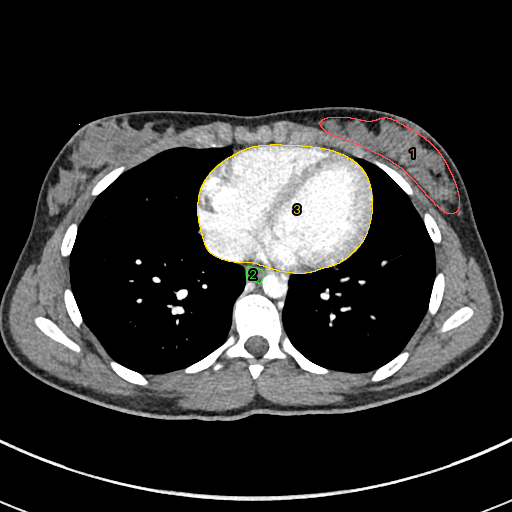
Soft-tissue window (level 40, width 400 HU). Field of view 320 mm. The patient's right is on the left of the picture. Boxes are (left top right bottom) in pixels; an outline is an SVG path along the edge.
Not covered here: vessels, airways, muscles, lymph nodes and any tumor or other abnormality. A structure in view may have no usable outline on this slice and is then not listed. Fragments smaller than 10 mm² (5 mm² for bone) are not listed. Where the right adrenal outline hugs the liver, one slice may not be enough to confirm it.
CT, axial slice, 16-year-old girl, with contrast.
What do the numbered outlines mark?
1: left breast
2: esophagus
3: heart
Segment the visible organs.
- Spinal canal: outline M253 336L263 337L268 344L267 351L260 356L251 354L245 348L244 345L246 341Z
- Right lung: outline M174 148L228 150L202 178L193 208L197 233L205 250L214 258L240 266L245 282L231 306V322L219 346L185 367L143 373L119 363L87 325L72 290L70 255L78 229L95 200L124 173Z with a hole M153 275L162 281L155 284L151 280Z with a hole M181 287L188 290V295L179 302L173 292Z with a hole M167 303L182 305L186 310L177 325L176 317L165 306Z
- Left lung: outline M362 161L382 170L409 199L433 245L435 274L425 313L403 348L374 369L343 371L319 365L302 354L292 344L284 328L282 312L291 278L338 270L366 240L374 220V191Z with a hole M344 275H349L350 279L341 284L338 280Z with a hole M326 287L330 288V298L323 302L319 293Z with a hole M342 305H350L352 309L341 312L339 308Z with a hole M331 311L336 318L330 327L327 324Z
- Heart: outline M270 144L333 150L352 159L365 172L372 195L369 227L360 245L339 263L311 272L293 273L252 262L221 259L206 248L197 215L198 195L204 180L218 164L233 154L252 146Z
- Esophagus: outline M247 266L256 267L263 271L264 274L260 283L254 281H247Z
- Right breast: outline M103 118L156 122L172 126L176 130L107 165L72 204L63 211L50 215L46 207L47 189L68 146L79 131Z
- Left breast: outline M327 117H350L366 121L387 117L423 136L438 150L453 176L459 195L458 210L454 213L444 212L400 167L373 151L326 132L319 122Z
- Bones: outline M40 317L45 318L53 323L68 339L79 347V350H73L45 334L39 328L35 321L37 318Z; outline M73 224L76 227L75 238L69 253L63 255L61 252V244L68 228Z; outline M66 290H69L72 294L81 316V321L79 325H76L72 321L65 306L64 294Z; outline M118 168L123 169L105 188L96 194L92 193L93 189L99 181L110 172Z; outline M113 362L138 373L146 381V383L138 384L124 379L113 369L111 365Z; outline M231 337L233 338V342L227 346L209 366L196 372L186 371L187 368L199 362L218 349Z; outline M250 294L263 296L275 307L281 331L277 344L284 357L265 358L264 356L269 349V343L263 336L257 334L251 335L243 344L244 349L251 357H232L228 355V350L239 339L235 320L236 304L244 296Z; (249 364 263 378); outline M286 338L291 345L306 359L324 368L327 371L325 373H314L302 368L295 358L284 349L283 342Z; outline M403 353H407V358L396 371L383 379H372L375 373L381 367Z; outline M377 162L387 166L398 173L407 182L412 192H406L377 164Z; outline M426 214L432 217L440 232V240L437 242H435L431 238L426 227L424 220Z; outline M439 274H441L444 278V290L438 308L434 313H432L429 309L430 298L434 282Z; outline M464 307H467L472 311L471 315L459 325L443 331L442 328L444 323L457 311Z
- Skin surface: outline M331 106L378 110L413 122L445 151L463 181L495 276L503 315L499 331L490 345L457 373L422 393L348 413H260L227 421L160 419L117 411L60 391L30 374L1 344V291L28 237L44 178L59 152L82 127L107 116L145 110L255 116Z